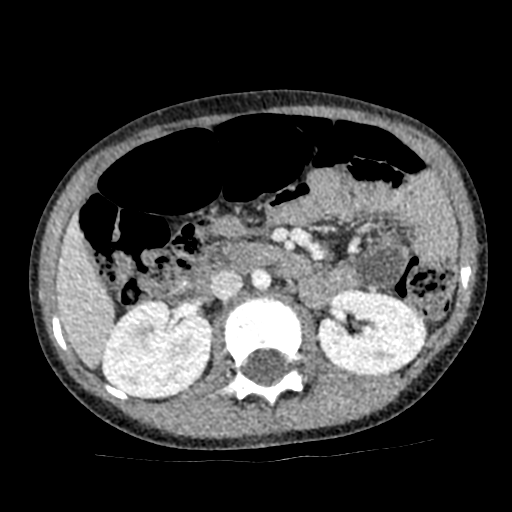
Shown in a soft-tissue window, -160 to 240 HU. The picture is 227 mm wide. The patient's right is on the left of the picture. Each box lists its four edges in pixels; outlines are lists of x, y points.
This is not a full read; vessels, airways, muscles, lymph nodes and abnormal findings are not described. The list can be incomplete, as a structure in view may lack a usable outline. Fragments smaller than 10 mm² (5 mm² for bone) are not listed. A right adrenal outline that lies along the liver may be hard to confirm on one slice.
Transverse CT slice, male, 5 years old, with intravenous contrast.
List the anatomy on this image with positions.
Liver at outline (75, 211) (82, 246) (112, 314) (110, 329) (93, 368) (87, 367) (80, 360) (70, 343) (60, 318) (56, 295) (56, 271) (60, 251). The large intestine is at outline (270, 111) (289, 113) (293, 124) (307, 136) (312, 158) (306, 171) (289, 185) (248, 203) (225, 202) (221, 198) (190, 215) (167, 215) (174, 231) (190, 220) (197, 224) (205, 239) (204, 250) (188, 282) (171, 303) (148, 299) (128, 308) (120, 307) (98, 278) (78, 226) (78, 210) (86, 195) (97, 190) (97, 177) (125, 152) (155, 136); outline (339, 118) (355, 119) (388, 129) (416, 152) (425, 161) (425, 166) (414, 173) (407, 173) (383, 161) (354, 153) (336, 130) (334, 122); outline (414, 253) (425, 264) (453, 264) (457, 267) (453, 303) (449, 313) (441, 321) (428, 322) (424, 320) (407, 301) (393, 290) (394, 284) (400, 277) (408, 258). Right kidney: outline (150, 301) (164, 304) (169, 309) (172, 322) (191, 316) (205, 318) (211, 327) (210, 351) (202, 373) (187, 388) (166, 397) (139, 398) (106, 379) (102, 372) (102, 359) (110, 334) (121, 318) (133, 307). The duodenum is at outline (220, 240) (273, 245) (279, 247) (283, 255) (274, 263) (255, 267) (246, 274) (227, 268) (217, 272) (211, 281) (212, 297) (210, 299) (180, 299) (178, 296) (192, 280) (205, 252) (214, 242). The small intestine is at outline (295, 113) (331, 119) (340, 141) (358, 158) (386, 164) (411, 176) (425, 170) (435, 173) (447, 190) (457, 218) (457, 260) (454, 263) (430, 262) (412, 251) (405, 258) (390, 293) (348, 287) (334, 293) (324, 309) (317, 311) (304, 303) (291, 284) (277, 274) (278, 264) (288, 251) (328, 264) (369, 250) (388, 234) (374, 213) (363, 214) (347, 223) (332, 218) (310, 227) (280, 224) (248, 238) (206, 235) (198, 218) (236, 214) (249, 226) (264, 225) (267, 222) (266, 201) (298, 182) (308, 172) (315, 156) (314, 144) (308, 133) (295, 123). The spinal canal is at outline (263, 347) (271, 347) (278, 350) (285, 356) (289, 365) (286, 374) (278, 382) (268, 386) (257, 383) (251, 379) (244, 370) (244, 361) (247, 356) (253, 351). Left kidney: outline (344, 290) (387, 295) (410, 307) (426, 329) (423, 346) (415, 357) (398, 369) (378, 375) (356, 374) (335, 365) (320, 344) (321, 321) (329, 318) (351, 335) (357, 334) (366, 325) (364, 319) (331, 305) (332, 298). The bones are at left=52, top=317, right=65, bottom=349; left=106, top=386, right=126, bottom=398; outline (265, 298) (280, 302) (295, 314) (299, 322) (301, 339) (295, 353) (298, 357) (290, 360) (277, 348) (259, 347) (250, 352) (237, 366) (226, 347) (226, 321) (238, 306) (247, 301); outline (292, 371) (295, 371) (300, 376) (302, 388) (299, 391) (286, 388) (275, 397) (273, 402) (271, 402) (265, 396) (254, 392) (248, 393) (240, 399) (234, 390) (227, 391) (225, 389) (236, 378) (238, 372) (260, 386) (270, 387) (277, 384) (284, 376); left=460, top=266, right=470, bottom=287. Skin surface at outline (267, 90) (329, 93) (387, 108) (428, 126) (453, 149) (471, 178) (485, 223) (487, 281) (479, 316) (456, 357) (428, 391) (399, 414) (363, 431) (320, 441) (233, 451) (182, 450) (139, 439) (107, 423) (84, 406) (62, 383) (42, 350) (29, 290) (30, 253) (38, 223) (54, 190) (75, 162) (122, 126) (156, 110) (190, 100).